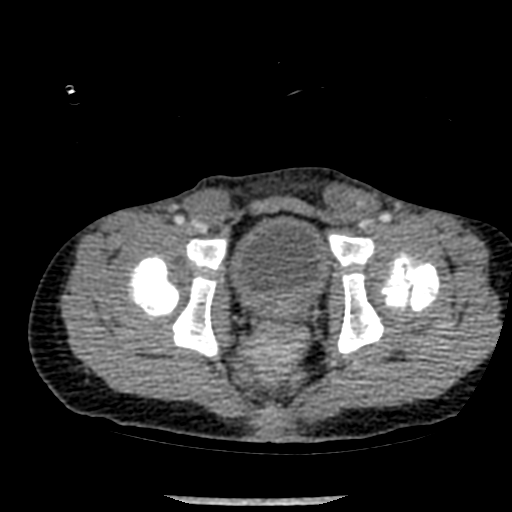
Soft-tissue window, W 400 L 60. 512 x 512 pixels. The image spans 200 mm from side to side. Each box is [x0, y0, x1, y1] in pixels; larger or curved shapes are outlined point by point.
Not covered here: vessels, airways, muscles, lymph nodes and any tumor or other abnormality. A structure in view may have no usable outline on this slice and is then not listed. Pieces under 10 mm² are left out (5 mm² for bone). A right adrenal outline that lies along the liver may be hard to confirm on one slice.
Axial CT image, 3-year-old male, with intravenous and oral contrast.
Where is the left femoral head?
Outline 399,251 431,264 435,267 438,275 436,298 425,307 415,311 392,309 387,307 382,300 382,289 386,275 392,260.
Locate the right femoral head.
Outline 151,257 160,258 165,263 168,279 179,294 175,306 167,313 158,316 147,314 133,303 128,295 128,281 132,269 144,258.
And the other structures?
- Urinary bladder: outline 278,216 299,218 318,230 327,249 329,269 323,288 313,300 292,311 267,312 240,302 229,268 241,237 259,222
- Rectum: outline 259,318 303,322 312,331 311,344 295,375 286,386 274,391 260,387 249,377 238,352 238,343 242,334
- Other bones: outline 197,277 215,282 209,314 211,330 217,344 217,351 211,356 195,349 176,345 173,337 174,331 172,326 189,303 193,280; outline 213,239 222,239 225,241 225,250 221,261 216,269 204,265 198,266 194,261 188,257 187,245 192,240; outline 332,234 343,235 353,238 368,238 371,240 373,244 373,251 364,263 361,264 352,262 344,266 332,251 329,239 329,237; outline 353,273 363,275 366,300 379,318 383,331 377,341 364,344 348,353 342,353 338,348 338,340 345,314 343,276
- Outer skin contour: outline 293,167 335,170 398,198 474,218 510,234 511,272 507,299 510,308 477,383 453,414 437,423 370,439 312,445 255,445 184,437 87,417 69,409 52,393 32,360 28,321 40,279 66,241 107,214 171,196 213,176